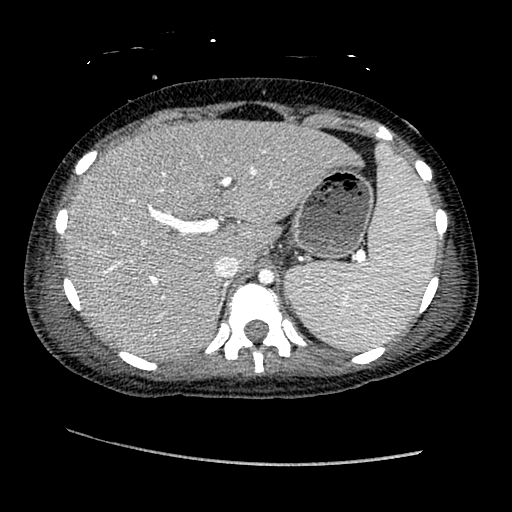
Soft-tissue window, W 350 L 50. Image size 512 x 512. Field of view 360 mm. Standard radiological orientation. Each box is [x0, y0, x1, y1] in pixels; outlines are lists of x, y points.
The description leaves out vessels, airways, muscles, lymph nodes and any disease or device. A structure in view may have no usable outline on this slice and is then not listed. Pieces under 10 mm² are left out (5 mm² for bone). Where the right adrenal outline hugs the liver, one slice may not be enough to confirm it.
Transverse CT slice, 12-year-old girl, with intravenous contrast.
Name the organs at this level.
Spinal canal, liver, spleen, stomach and right adrenal gland.
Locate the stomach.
Outline 335,169 348,169 363,176 371,187 372,205 365,230 356,247 345,255 327,257 303,248 297,242 295,226 306,195 320,178.
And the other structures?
Spinal canal: [244, 319, 268, 341]
Liver: outline 208,120 275,121 312,128 352,148 363,159 364,166 333,166 321,173 305,190 274,240 236,275 222,282 217,297 215,332 199,351 170,359 148,359 109,343 88,318 67,261 71,209 90,170 119,143 151,128
Spleen: outline 378,142 390,145 411,166 427,192 435,228 434,257 429,279 409,321 381,344 364,349 345,349 320,339 301,322 286,294 284,276 292,266 305,262 359,264 366,259 367,231 377,201 375,146
Right adrenal gland: outline 227,281 228,284 219,314 219,308 224,289 222,286
Skeleton: [55, 209, 68, 232]; outline 66,279 68,279 72,283 76,291 80,302 80,309 75,308 65,294 63,284 64,280; outline 91,152 96,153 94,160 84,171 81,173 77,173 76,166 78,162 85,155; outline 123,351 148,362 154,363 155,368 147,370 133,366 120,356 119,354; outline 248,284 255,284 265,290 270,290 276,296 281,320 286,319 290,322 303,340 304,344 300,345 287,339 290,345 288,356 280,355 274,345 268,346 263,342 269,327 266,322 257,318 245,324 244,334 252,344 240,347 236,358 228,359 226,357 225,342 212,352 206,351 218,334 221,325 223,323 230,325 228,321 231,314 230,304 234,294 240,287; [254, 352, 263, 372]; outline 375,347 382,347 384,350 374,360 363,364 354,362 352,360 354,357; [376, 126, 391, 139]; [415, 161, 431, 180]; outline 434,277 437,278 436,290 428,305 422,311 420,311 423,295 430,280; [435, 210, 447, 234]
Outer skin contour: outline 241,77 293,78 351,90 378,102 410,123 434,148 461,197 475,245 479,274 473,318 463,337 450,351 392,377 345,391 292,399 236,399 127,395 77,375 45,348 26,309 24,262 38,204 62,159 94,125 139,96 181,82